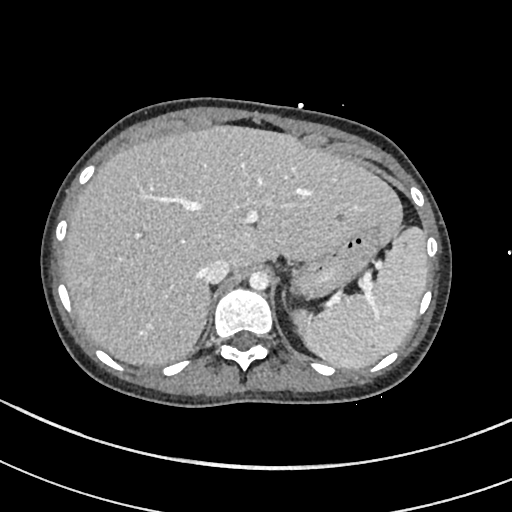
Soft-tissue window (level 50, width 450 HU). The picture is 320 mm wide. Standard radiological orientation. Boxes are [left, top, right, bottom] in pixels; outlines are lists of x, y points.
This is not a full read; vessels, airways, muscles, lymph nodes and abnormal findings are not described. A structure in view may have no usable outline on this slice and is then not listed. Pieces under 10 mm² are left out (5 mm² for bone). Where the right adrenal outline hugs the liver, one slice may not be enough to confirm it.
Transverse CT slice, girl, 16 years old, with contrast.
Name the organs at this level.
Spinal canal, liver, spleen, stomach and left adrenal gland.
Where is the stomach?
Outline 372,228 376,229 376,251 356,274 325,295 307,300 292,296 289,285 294,268 328,254 356,235.
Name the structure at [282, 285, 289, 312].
Left adrenal gland.
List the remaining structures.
- Spinal canal: [232, 330, 255, 350]
- Liver: outline 220,125 288,134 310,148 365,168 387,184 398,197 403,212 401,223 382,247 376,225 357,232 308,261 293,261 281,253 273,259 263,259 234,271 226,259 218,258 194,273 207,281 210,301 192,348 179,359 162,365 140,366 121,361 86,335 68,295 64,279 64,250 73,209 96,171 115,154 152,138
- Spleen: outline 410,227 419,228 424,235 426,278 407,334 395,348 364,367 345,369 325,361 304,342 290,313 297,309 319,313 357,292 367,290 376,280 396,238
- Skeleton: [56, 220, 66, 240]; [58, 284, 70, 311]; [79, 166, 94, 183]; [96, 350, 122, 370]; [163, 361, 188, 375]; [215, 289, 271, 337]; outline 223,345 230,346 239,351 247,351 254,346 260,345 265,348 267,352 264,357 252,360 244,370 234,359 228,359 221,354 221,347; [312, 363, 334, 375]; [371, 353, 397, 371]; [411, 187, 423, 206]; [419, 291, 431, 313]; [427, 238, 437, 256]
- Outer skin contour: outline 204,96 298,106 358,122 388,138 427,185 449,238 451,284 443,317 427,352 396,385 376,395 342,403 242,402 213,407 175,407 137,399 103,385 93,379 64,346 48,309 40,274 42,236 58,189 82,155 125,116 160,102